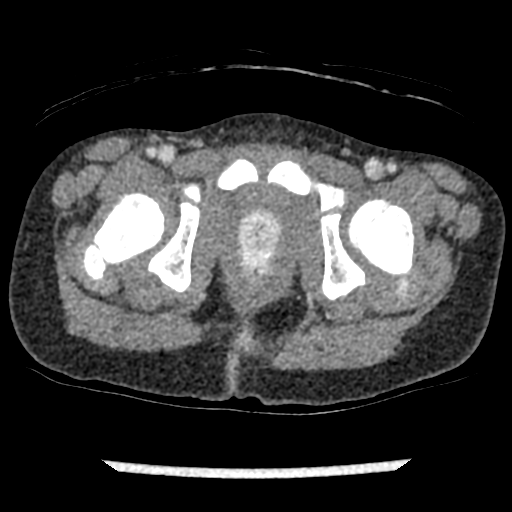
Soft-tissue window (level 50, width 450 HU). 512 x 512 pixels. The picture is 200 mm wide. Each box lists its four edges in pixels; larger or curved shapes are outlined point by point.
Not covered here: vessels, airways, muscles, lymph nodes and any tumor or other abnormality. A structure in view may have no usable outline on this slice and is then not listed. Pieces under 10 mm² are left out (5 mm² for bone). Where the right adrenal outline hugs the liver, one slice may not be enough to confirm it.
Axial CT image, 4-year-old female, contrast-enhanced.
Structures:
- Right proximal femur: outline (131, 194) (145, 195) (156, 204) (163, 220) (161, 235) (156, 243) (143, 251) (114, 262) (105, 260) (102, 275) (94, 277) (86, 270) (85, 252) (95, 243) (96, 234) (114, 208)
- Rectum: outline (253, 204) (277, 207) (284, 214) (287, 222) (286, 248) (279, 269) (265, 287) (256, 291) (243, 287) (236, 279) (229, 249) (229, 230) (234, 215) (240, 209)
- Urinary bladder: left=242, top=183, right=278, bottom=202
- Left proximal femur: outline (372, 200) (382, 200) (398, 206) (409, 217) (413, 234) (411, 262) (408, 270) (402, 274) (389, 272) (372, 262) (350, 236) (352, 218) (364, 204)
- Other bones: outline (183, 202) (188, 202) (199, 210) (199, 219) (190, 258) (190, 283) (183, 291) (179, 292) (166, 285) (157, 274) (149, 271) (148, 264) (177, 231) (181, 216) (180, 205); left=184, top=185, right=200, bottom=202; left=218, top=159, right=258, bottom=189; outline (288, 160) (297, 164) (314, 184) (320, 183) (341, 189) (343, 191) (343, 204) (341, 206) (334, 206) (328, 210) (322, 211) (320, 194) (315, 188) (312, 187) (306, 194) (297, 194) (278, 183) (268, 182) (267, 176) (270, 170) (276, 164); outline (332, 213) (338, 213) (340, 215) (338, 232) (341, 244) (351, 260) (363, 271) (365, 280) (362, 285) (358, 285) (345, 295) (338, 296) (334, 299) (328, 298) (322, 291) (325, 263) (321, 218)
- Skin surface: outline (247, 113) (292, 116) (377, 145) (439, 156) (470, 169) (490, 185) (507, 216) (509, 236) (489, 321) (478, 345) (460, 365) (436, 377) (366, 399) (326, 406) (285, 407) (264, 404) (254, 396) (234, 397) (230, 401) (201, 401) (79, 380) (50, 370) (26, 350) (12, 322) (9, 279) (22, 215) (30, 192) (47, 165) (72, 144) (103, 132) (127, 128) (188, 129)